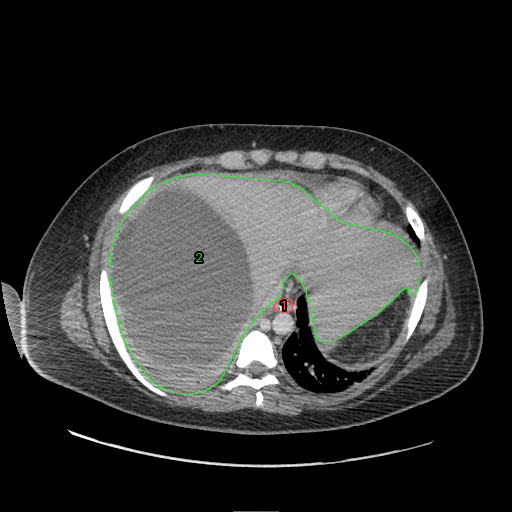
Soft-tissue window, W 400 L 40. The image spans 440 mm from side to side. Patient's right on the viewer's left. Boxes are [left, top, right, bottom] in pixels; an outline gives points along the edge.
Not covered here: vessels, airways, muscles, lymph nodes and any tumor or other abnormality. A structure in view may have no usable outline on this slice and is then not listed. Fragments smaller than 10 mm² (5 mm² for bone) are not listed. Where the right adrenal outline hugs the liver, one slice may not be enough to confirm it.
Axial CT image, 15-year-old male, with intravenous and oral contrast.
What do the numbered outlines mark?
1: esophagus
2: liver
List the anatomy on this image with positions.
- Liver: outline 189,174 290,182 342,222 397,236 411,247 418,260 419,280 415,293 411,296 407,288 403,289 369,319 325,343 316,338 306,292 291,273 283,281 280,295 245,331 216,384 189,394 158,386 141,369 122,337 110,286 110,253 121,221 140,198 161,182
- Spinal canal: outline 254,361 259,361 263,365 264,369 262,373 255,375 249,372 249,364
- Esophagus: outline 282,298 290,299 292,301 292,309 290,311 282,312 276,311 274,309 274,304 279,299
- Left lung: outline 300,298 305,301 307,325 322,356 331,364 347,372 362,373 364,375 362,379 354,381 340,391 316,392 301,386 289,373 282,358 282,348 287,339 298,330 296,310
- Heart: outline 329,178 345,180 367,191 376,200 377,210 371,215 363,215 354,212 331,200 322,188 325,181
- Skeleton: outline 103,271 106,273 107,276 110,288 110,295 112,298 112,305 116,317 116,323 118,325 118,329 125,350 131,362 143,378 155,388 161,391 164,394 163,395 150,389 135,376 123,360 113,342 103,314 99,291 100,278; outline 147,178 152,179 147,189 125,211 121,212 120,207 122,202 130,190 136,184; outline 240,374 243,374 251,379 260,380 267,375 273,375 277,380 277,383 267,384 258,389 245,384 237,385 231,389 225,388 225,386 229,382 234,380; outline 253,331 261,332 267,337 271,343 273,356 276,361 275,365 272,367 268,367 256,359 252,360 246,366 243,367 240,367 236,363 241,343 244,338; [256, 392, 263, 405]; outline 409,207 417,214 421,220 423,226 422,238 420,238 416,234 408,220 406,209; outline 424,282 426,283 427,287 424,307 415,327 411,334 408,336 408,321 411,314 411,310 419,287
- Outer skin contour: outline 202,124 300,124 345,128 379,138 421,165 443,193 459,223 479,285 483,338 477,362 466,379 431,401 356,427 292,435 235,435 149,421 53,383 37,373 16,345 2,290 7,286 21,286 30,259 46,229 71,194 97,168 146,138